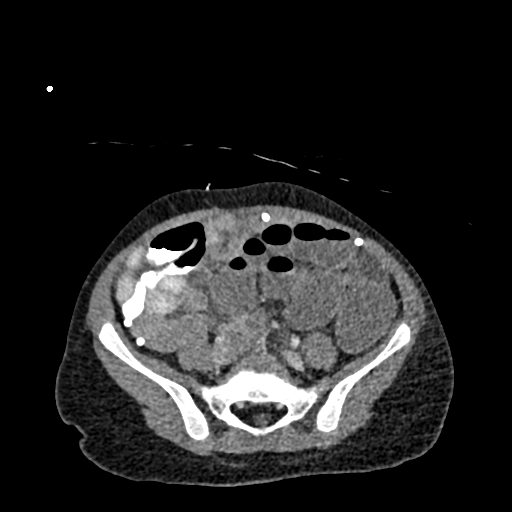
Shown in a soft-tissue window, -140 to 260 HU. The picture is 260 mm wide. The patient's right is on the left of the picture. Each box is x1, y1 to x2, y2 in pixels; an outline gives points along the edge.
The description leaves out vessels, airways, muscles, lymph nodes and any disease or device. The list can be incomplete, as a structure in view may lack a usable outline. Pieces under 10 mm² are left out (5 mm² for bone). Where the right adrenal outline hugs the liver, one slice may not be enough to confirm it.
Pediatric CT, axial slice, 3 y, boy, with contrast.
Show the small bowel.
Outline [233, 212, 278, 213, 343, 228, 367, 243, 385, 266, 391, 283, 386, 285, 356, 273, 306, 264, 289, 285, 287, 303, 269, 297, 262, 301, 265, 330, 247, 352, 232, 361, 225, 361, 220, 355, 222, 340, 205, 329, 193, 334, 170, 353, 138, 345, 124, 324, 115, 294, 116, 282, 126, 259, 146, 239, 164, 228].
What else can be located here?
Large bowel: outline [306, 266, 354, 274, 391, 289, 396, 297, 397, 313, 386, 333, 369, 348, 359, 353, 347, 353, 334, 339, 334, 318, 325, 326, 314, 329, 292, 328, 284, 353, 273, 355, 269, 349, 272, 334, 281, 324, 283, 310, 291, 301, 290, 288]
Bone: outline [106, 323, 111, 324, 128, 351, 144, 367, 175, 382, 187, 391, 193, 403, 205, 419, 208, 434, 203, 439, 195, 439, 188, 433, 180, 409, 165, 389, 125, 362, 103, 344, 99, 338, 99, 334, 102, 326]; outline [243, 370, 257, 374, 273, 374, 299, 390, 309, 392, 314, 389, 315, 400, 301, 417, 265, 433, 254, 434, 230, 425, 213, 412, 202, 394, 202, 388, 221, 386] with a hole [245, 399, 278, 401, 288, 407, 288, 413, 273, 426, 258, 430, 242, 423, 229, 411, 228, 407, 232, 402]; outline [403, 323, 409, 328, 409, 340, 372, 367, 353, 384, 344, 398, 337, 424, 333, 429, 329, 431, 322, 431, 319, 429, 317, 426, 318, 413, 327, 401, 334, 387, 343, 379, 373, 361, 384, 350, 396, 330]
Body surface (skin): outline [268, 181, 298, 184, 340, 204, 390, 241, 418, 273, 443, 326, 453, 363, 451, 400, 437, 439, 421, 455, 385, 469, 311, 475, 242, 486, 139, 481, 100, 468, 84, 454, 75, 432, 58, 410, 55, 394, 70, 320, 86, 276, 124, 225, 154, 200, 179, 190, 226, 188]